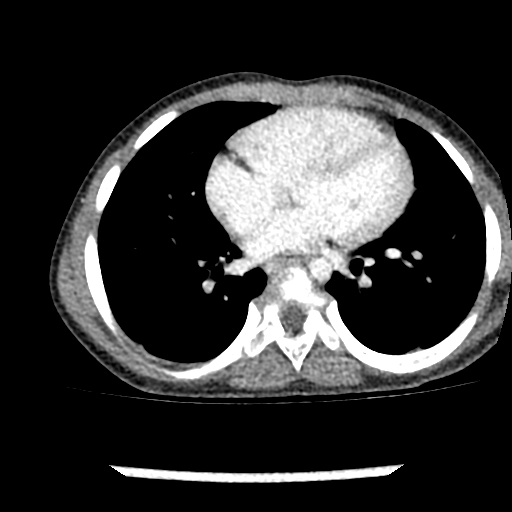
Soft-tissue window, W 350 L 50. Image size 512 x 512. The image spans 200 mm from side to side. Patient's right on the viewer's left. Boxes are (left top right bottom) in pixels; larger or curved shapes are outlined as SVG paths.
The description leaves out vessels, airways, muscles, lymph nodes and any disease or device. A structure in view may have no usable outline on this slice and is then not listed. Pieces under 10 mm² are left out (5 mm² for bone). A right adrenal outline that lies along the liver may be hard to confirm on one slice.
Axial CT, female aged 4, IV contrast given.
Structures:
[{"structure": "spinal canal", "location": ["(280 305 304 327)"]},
{"structure": "right lung", "location": ["outline M214 102H255L269 104L273 109L237 127L209 162L203 180V198L207 209L227 235L229 245L238 252L235 254L227 249L213 261L197 257L196 273L205 272L199 287L203 296H210L220 281L215 278L216 274L222 278H242L256 269L265 275V284L247 302L245 320L225 348L206 359L179 361L149 351L118 322L104 284L98 236L106 205L122 173L136 155L177 118Z"]},
{"structure": "left lung", "location": ["outline M401 120L426 132L466 180L483 217L485 260L481 282L471 306L442 339L427 347L418 343L402 353H386L365 345L348 328L340 314L337 299L326 285L337 273L361 296L375 288L367 270L376 264V256L365 255L362 250L386 236L407 212L419 189L410 152L396 129Z with a hole M389 245L403 249L405 257L416 268L410 270L398 260L379 257V251Z"]},
{"structure": "heart", "location": ["outline M308 106L352 110L383 126L399 143L409 163L411 189L407 200L398 215L380 233L342 249H276L247 242L230 232L210 207L206 198L210 168L223 146L242 130L282 111Z"]},
{"structure": "esophagus", "location": ["(278 251 301 262)"]},
{"structure": "bones", "location": ["outline M89 238H92L94 240L97 250L99 270L109 309L111 320L110 323L106 322L98 310L88 287L86 279L84 251L86 242Z", "(96 167 119 208)", "(136 113 173 145)", "outline M294 268L305 273L311 290L322 299L317 310L324 319L327 318L328 305L335 303L349 332L362 345L381 354L399 356L428 349L469 318L473 317L474 322L462 341L442 359L403 373L373 367L353 355L342 343L331 348L318 336L298 367L272 341L254 355L242 353L223 367L197 377L177 375L200 368L219 356L242 330L251 305L260 312L275 305L285 336L291 339L300 336L309 308L300 301L284 297L281 290Z", "outline M437 136H440L448 141L464 159L470 169V177H467L462 172L438 140Z", "(485 209 501 277)"]},
{"structure": "skin surface", "location": ["outline M239 72L285 78L345 75L374 80L436 108L472 139L489 161L505 196L511 235L510 287L502 323L492 344L480 357L448 377L396 391L264 399L186 398L157 395L130 386L105 368L76 339L54 304L50 266L60 229L84 178L108 144L156 102L203 80Z"]}]